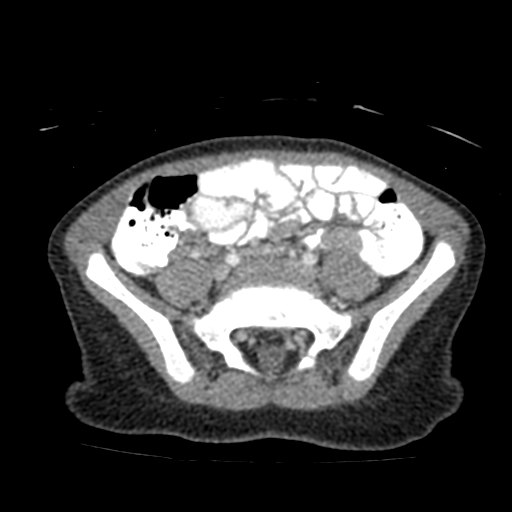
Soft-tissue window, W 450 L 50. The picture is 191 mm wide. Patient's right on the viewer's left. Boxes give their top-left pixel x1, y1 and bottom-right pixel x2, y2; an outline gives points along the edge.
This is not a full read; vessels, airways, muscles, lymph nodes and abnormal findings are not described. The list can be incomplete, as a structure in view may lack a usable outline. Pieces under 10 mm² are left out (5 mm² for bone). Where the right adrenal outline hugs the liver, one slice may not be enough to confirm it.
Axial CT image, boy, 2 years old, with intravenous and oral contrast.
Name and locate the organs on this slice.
[{"structure": "large intestine", "location": ["outline [185, 171, 196, 171, 199, 177, 199, 191, 185, 207, 186, 216, 195, 229, 178, 234, 171, 258, 162, 269, 148, 276, 129, 273, 114, 260, 110, 240, 130, 192, 152, 174]", "x1=239 y1=241 x2=289 y2=260"]},
{"structure": "small intestine", "location": ["outline [252, 156, 296, 164, 355, 164, 385, 179, 403, 199, 422, 230, 424, 244, 421, 254, 398, 273, 382, 276, 352, 251, 336, 249, 324, 254, 293, 237, 276, 237, 172, 263, 181, 234, 198, 229, 188, 215, 188, 205, 200, 193, 200, 174]"]},
{"structure": "bones", "location": ["outline [94, 253, 100, 253, 103, 256, 114, 275, 129, 292, 167, 319, 186, 360, 193, 370, 189, 380, 181, 382, 168, 373, 160, 345, 148, 325, 127, 304, 88, 277, 86, 274, 88, 261]", "outline [251, 286, 292, 286, 306, 291, 337, 314, 350, 316, 350, 326, 332, 347, 322, 348, 315, 354, 311, 366, 301, 369, 298, 366, 315, 341, 310, 329, 262, 325, 235, 327, 228, 335, 229, 340, 253, 372, 231, 367, 224, 355, 211, 349, 195, 331, 194, 320, 207, 315, 232, 292]", "outline [440, 242, 444, 242, 450, 247, 453, 252, 454, 264, 402, 311, 382, 344, 373, 371, 362, 380, 355, 379, 349, 374, 348, 370, 372, 318, 414, 283, 428, 264]"]},
{"structure": "skin surface", "location": ["outline [246, 134, 322, 137, 352, 144, 447, 192, 462, 203, 477, 221, 484, 242, 484, 261, 477, 289, 455, 345, 459, 400, 453, 412, 420, 439, 378, 452, 334, 451, 275, 440, 212, 444, 164, 436, 110, 433, 87, 425, 73, 412, 69, 393, 77, 369, 77, 353, 48, 260, 48, 245, 54, 228, 92, 190, 145, 158, 203, 139]"]}]